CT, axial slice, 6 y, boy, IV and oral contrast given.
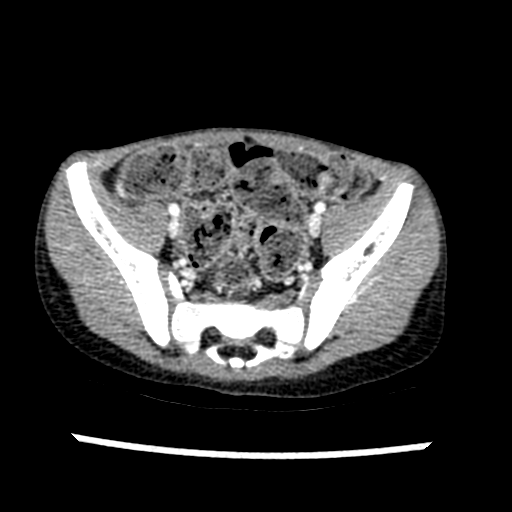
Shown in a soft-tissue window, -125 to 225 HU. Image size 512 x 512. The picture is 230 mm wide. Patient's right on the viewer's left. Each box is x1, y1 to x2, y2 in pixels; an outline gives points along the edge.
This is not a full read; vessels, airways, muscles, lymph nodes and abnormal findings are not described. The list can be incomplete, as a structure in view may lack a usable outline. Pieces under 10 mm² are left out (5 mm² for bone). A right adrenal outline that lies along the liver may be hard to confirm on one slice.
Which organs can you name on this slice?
Large intestine and small intestine.
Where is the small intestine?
Outline [195, 142, 224, 145, 229, 195, 249, 215, 252, 227, 240, 246, 202, 271, 192, 267, 179, 244, 179, 199, 142, 199, 124, 187, 120, 176, 120, 164, 138, 150, 162, 143].
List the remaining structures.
- Large intestine: x1=115 y1=179 x2=125 y2=197; outline [233, 140, 310, 152, 335, 151, 364, 166, 371, 174, 372, 182, 364, 194, 349, 202, 309, 198, 304, 224, 307, 245, 300, 262, 279, 281, 264, 281, 249, 291, 230, 295, 219, 292, 210, 284, 210, 271, 240, 249, 254, 230, 254, 217, 232, 196, 232, 171, 227, 147]
- Bones: outline [76, 162, 85, 162, 91, 191, 116, 231, 129, 244, 157, 262, 157, 274, 168, 307, 169, 340, 165, 345, 157, 343, 148, 333, 124, 278, 77, 214, 66, 175, 66, 170]; x1=170 y1=278 x2=182 y2=297; outline [183, 302, 241, 304, 268, 311, 300, 308, 303, 316, 302, 335, 296, 343, 282, 343, 294, 348, 288, 357, 274, 355, 256, 365, 248, 366, 246, 362, 258, 353, 257, 346, 269, 350, 276, 348, 279, 340, 276, 330, 270, 325, 264, 325, 252, 335, 233, 338, 222, 333, 214, 325, 208, 325, 199, 333, 197, 349, 190, 353, 186, 348, 187, 342, 179, 341, 172, 332, 172, 316, 176, 306]; x1=206 y1=347 x2=224 y2=363; x1=229 y1=358 x2=243 y2=367; outline [404, 182, 413, 187, 398, 234, 352, 292, 329, 333, 318, 345, 308, 349, 304, 341, 310, 305, 323, 280, 322, 268, 334, 256, 352, 246, 371, 227, 397, 187]
- Skin surface: outline [214, 127, 303, 134, 403, 162, 424, 178, 441, 211, 448, 250, 444, 326, 437, 346, 427, 358, 401, 373, 348, 391, 320, 398, 287, 400, 231, 396, 139, 379, 89, 359, 59, 334, 41, 303, 33, 260, 40, 205, 57, 168, 67, 157, 81, 150]